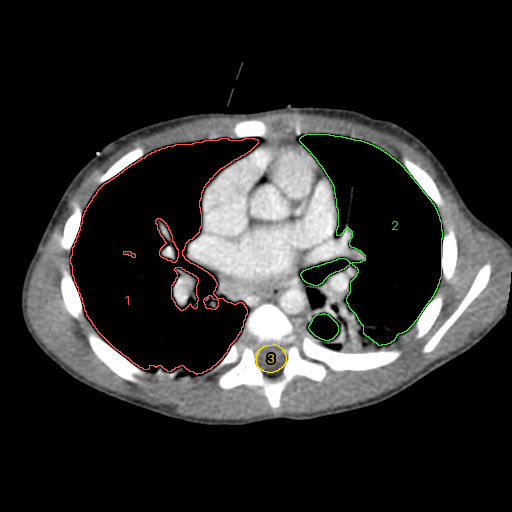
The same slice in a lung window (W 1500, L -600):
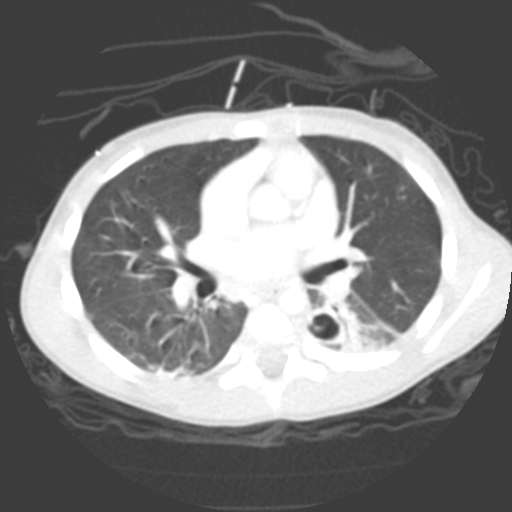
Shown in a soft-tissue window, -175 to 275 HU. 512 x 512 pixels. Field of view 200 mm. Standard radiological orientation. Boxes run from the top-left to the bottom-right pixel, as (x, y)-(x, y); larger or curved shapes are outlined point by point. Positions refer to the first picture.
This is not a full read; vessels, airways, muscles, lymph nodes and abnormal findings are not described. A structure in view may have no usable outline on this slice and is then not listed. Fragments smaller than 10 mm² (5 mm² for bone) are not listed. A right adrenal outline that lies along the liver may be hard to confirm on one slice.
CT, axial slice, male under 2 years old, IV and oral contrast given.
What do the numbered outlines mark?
1: right lung
2: left lung
3: spinal canal
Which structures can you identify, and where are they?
Spinal canal: (255, 344)-(286, 372)
Right lung: outline (220, 138) (254, 138) (258, 143) (221, 168) (205, 185) (199, 201) (201, 226) (185, 244) (182, 254) (213, 276) (217, 283) (213, 293) (218, 298) (244, 304) (247, 314) (243, 326) (223, 357) (202, 373) (196, 374) (182, 365) (171, 371) (160, 365) (143, 369) (115, 349) (97, 331) (84, 310) (70, 263) (82, 216) (104, 183) (147, 154) (175, 144) with a hole (158, 218) (168, 227) (178, 250) (174, 262) (159, 254) (166, 242) (157, 228) (155, 221) with a hole (176, 267) (198, 279) (195, 308) (190, 303) (181, 310) (171, 297) (171, 286) (177, 277)
Left lung: outline (305, 134) (342, 136) (380, 148) (404, 167) (437, 210) (442, 230) (439, 283) (414, 323) (390, 343) (378, 345) (366, 336) (346, 302) (350, 281) (358, 271) (351, 263) (318, 285) (305, 282) (300, 275) (305, 269) (338, 258) (345, 258) (351, 263) (365, 259) (359, 250) (349, 245) (352, 232) (347, 227) (336, 235) (338, 210) (334, 187) (316, 159) (299, 141); (308, 313)-(338, 340)
Heart: outline (263, 145) (297, 145) (319, 167) (330, 185) (335, 207) (336, 219) (331, 235) (303, 249) (291, 268) (272, 276) (240, 277) (188, 257) (188, 245) (203, 231) (202, 199) (207, 188) (224, 170)
Esophagus: (258, 280)-(285, 302)
Bones: (60, 208)-(80, 248); (61, 272)-(81, 317); outline (91, 335) (95, 336) (109, 346) (139, 371) (138, 373) (132, 374) (132, 380) (126, 379) (118, 375) (98, 357) (90, 343); outline (137, 149) (140, 149) (142, 152) (140, 156) (112, 176) (103, 181) (100, 180) (100, 178) (115, 163) (125, 155); outline (292, 347) (297, 349) (299, 356) (303, 360) (322, 366) (325, 370) (325, 375) (319, 381) (305, 375) (297, 374) (293, 376) (281, 391) (279, 405) (277, 407) (272, 407) (264, 393) (264, 387) (261, 385) (240, 384) (231, 388) (224, 388) (220, 385) (220, 379) (241, 361) (245, 348) (252, 351) (255, 365) (267, 383) (275, 384) (281, 382) (285, 379) (284, 368) (288, 360) (288, 351); (222, 346)-(237, 363); (235, 121)-(265, 136); (248, 304)-(292, 341); outline (306, 337) (323, 348) (339, 353) (369, 353) (384, 351) (396, 352) (398, 355) (392, 361) (386, 364) (366, 370) (335, 370) (324, 361) (310, 357) (305, 353) (303, 349) (303, 341); outline (406, 160) (416, 165) (429, 176) (438, 191) (441, 199) (440, 204) (438, 204) (417, 181) (406, 166); (417, 298)-(441, 337); outline (486, 265) (489, 266) (490, 271) (485, 287) (469, 303) (446, 330) (433, 349) (430, 351) (424, 351) (424, 348) (427, 343) (459, 307) (470, 290) (479, 271); (442, 230)-(457, 279)
Skin surface: outline (283, 107) (338, 109) (389, 122) (413, 135) (433, 154) (469, 208) (493, 230) (510, 240) (511, 282) (507, 300) (510, 307) (497, 323) (469, 349) (400, 392) (358, 409) (307, 419) (234, 425) (186, 421) (98, 391) (55, 363) (28, 329) (22, 307) (23, 286) (46, 227) (81, 170) (109, 144) (154, 124) (199, 114) (241, 114)